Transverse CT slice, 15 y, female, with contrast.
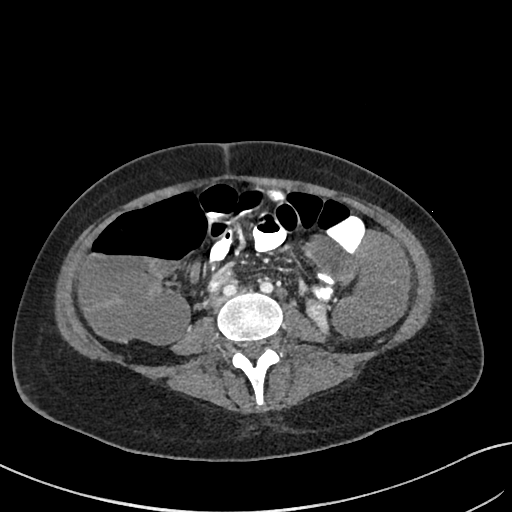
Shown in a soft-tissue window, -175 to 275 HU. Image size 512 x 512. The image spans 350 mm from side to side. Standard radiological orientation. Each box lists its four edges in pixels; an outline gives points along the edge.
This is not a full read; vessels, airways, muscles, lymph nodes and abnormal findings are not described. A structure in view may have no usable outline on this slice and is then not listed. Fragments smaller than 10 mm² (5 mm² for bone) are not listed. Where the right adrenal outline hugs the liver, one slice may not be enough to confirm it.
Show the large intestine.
Outline (180, 190) (191, 190) (195, 194) (208, 220) (208, 230) (199, 247) (161, 281) (162, 286) (180, 295) (189, 306) (190, 319) (185, 332) (166, 345) (139, 338) (114, 341) (100, 336) (84, 318) (78, 300) (78, 272) (88, 245) (110, 219) (124, 210); outline (366, 229) (388, 234) (399, 243) (409, 265) (410, 291) (405, 313) (398, 321) (372, 335) (356, 337) (337, 330) (331, 317) (335, 304) (351, 293) (358, 278) (355, 252).
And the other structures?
- Small intestine: left=189, top=256, right=203, bottom=285; outline (215, 182) (227, 182) (241, 192) (269, 188) (329, 196) (347, 205) (351, 213) (362, 221) (364, 229) (353, 252) (357, 276) (348, 286) (337, 287) (326, 303) (328, 336) (308, 317) (305, 297) (298, 294) (299, 278) (313, 284) (318, 281) (315, 272) (320, 268) (301, 247) (312, 234) (309, 230) (297, 229) (277, 248) (259, 252) (254, 248) (251, 233) (255, 214) (249, 212) (234, 222) (233, 244) (224, 258) (209, 260) (213, 243) (208, 237) (210, 222) (198, 194); outline (228, 261) (235, 262) (232, 271) (238, 284) (226, 284) (211, 295) (206, 293) (207, 284) (213, 274) (220, 266)
- Bones: left=218, top=293, right=282, bottom=340; outline (267, 349) (273, 350) (277, 354) (279, 359) (275, 363) (271, 364) (265, 371) (262, 394) (263, 402) (261, 404) (258, 404) (256, 401) (256, 396) (252, 383) (244, 371) (233, 364) (232, 358) (236, 353) (240, 353) (248, 359) (253, 367) (255, 367) (257, 365) (259, 357)
- Skin surface: outline (244, 140) (285, 142) (343, 158) (393, 184) (433, 218) (455, 248) (471, 290) (483, 348) (481, 374) (474, 387) (444, 407) (361, 439) (310, 453) (254, 461) (193, 461) (132, 453) (34, 411) (21, 398) (14, 381) (14, 322) (32, 266) (63, 214) (98, 180) (140, 156) (182, 144)